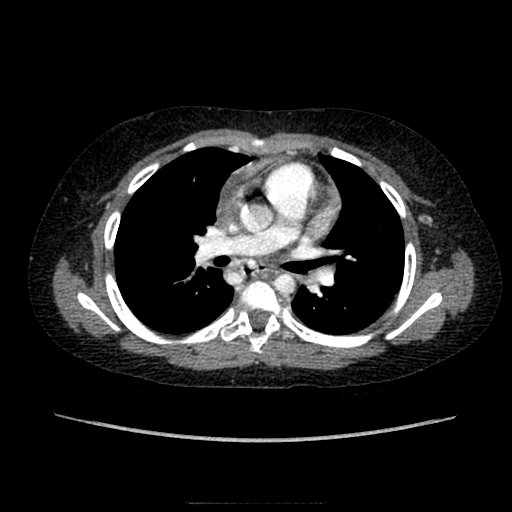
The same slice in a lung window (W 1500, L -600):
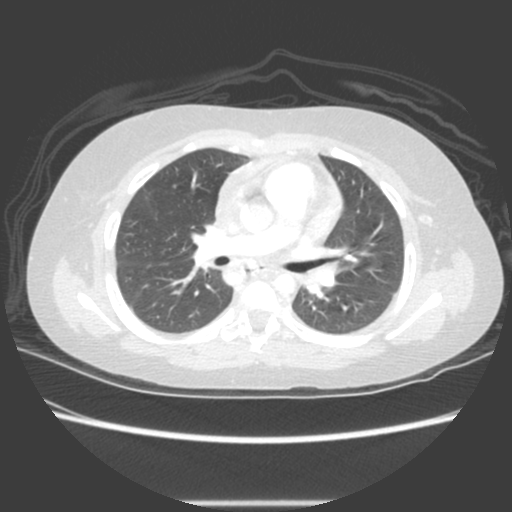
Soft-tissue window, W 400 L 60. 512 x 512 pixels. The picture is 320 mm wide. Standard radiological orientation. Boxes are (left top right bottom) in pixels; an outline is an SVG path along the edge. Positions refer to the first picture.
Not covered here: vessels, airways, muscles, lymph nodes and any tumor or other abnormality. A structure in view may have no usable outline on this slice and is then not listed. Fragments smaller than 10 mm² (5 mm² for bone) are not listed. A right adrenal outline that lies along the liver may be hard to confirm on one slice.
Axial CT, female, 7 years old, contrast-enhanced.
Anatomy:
[{"structure": "right lung", "location": ["outline M209 147L242 154L248 161L233 170L219 190L215 220L205 227L203 233L192 236L197 246L193 254L194 265L183 281H188L199 268L215 267L216 258L225 256L228 261L220 267L221 276L233 289V295L227 307L206 325L183 333H167L139 319L122 296L116 279V236L126 206L147 180L180 156Z"]},
{"structure": "esophagus", "location": ["(240 261 268 278)"]},
{"structure": "spinal canal", "location": ["(249 312 267 328)"]},
{"structure": "left lung", "location": ["outline M321 155L353 164L369 176L391 203L403 231V273L397 291L374 321L349 333H326L314 329L292 308L301 287L319 298L324 295L322 289L335 283L336 263H324L304 273L285 267L289 262L335 256L353 262L356 260L344 248L324 245L342 210V196L320 160Z"]},
{"structure": "skeleton", "location": ["outline M79 293L86 295L118 329L116 330L112 328L97 313L91 309L84 307L78 299Z", "(104 212 119 247)", "outline M109 276L114 281L121 298L133 316L153 336L166 343H157L140 337L124 324L112 307L109 296L107 294L106 278Z", "outline M154 164H157V168L153 175L143 183V186L139 190L129 192L128 187L134 177L145 168Z", "(184 143 195 150)", "outline M231 308L233 309V318L230 324L231 325L239 317L241 312H245L248 317L249 324L251 326V331L249 333L238 334L227 341L221 336L220 328L217 334L208 340L202 342L188 341L198 332L221 318Z", "(246 281 279 314)", "outline M272 315L275 316L281 329V332L277 334L270 331L267 335V339L260 345V350H253L250 339L259 338L267 333L265 327L269 318Z", "outline M286 307L290 316L296 322L312 331L335 337H369L363 343L350 347L329 346L305 340L290 328L281 317L283 310Z", "(331 148 359 164)", "outline M382 182L393 188L401 198L405 209L404 215H401L399 213L384 192L381 187Z", "outline M436 292L439 293L442 298L436 306L423 312L406 328L392 338L388 339L386 337L389 333L396 330L409 319L427 299L433 293Z", "outline M409 244L413 247L415 252V272L408 296L402 306L396 310L404 277L406 256L405 253L406 248Z"]},
{"structure": "outer skin contour", "location": ["outline M174 106L249 110L351 108L385 116L420 134L449 161L462 179L495 247L501 269V296L488 326L463 350L419 373L396 381L347 388L247 390L171 387L103 370L65 351L40 325L28 291L30 249L42 214L68 167L97 137L125 120Z"]}]